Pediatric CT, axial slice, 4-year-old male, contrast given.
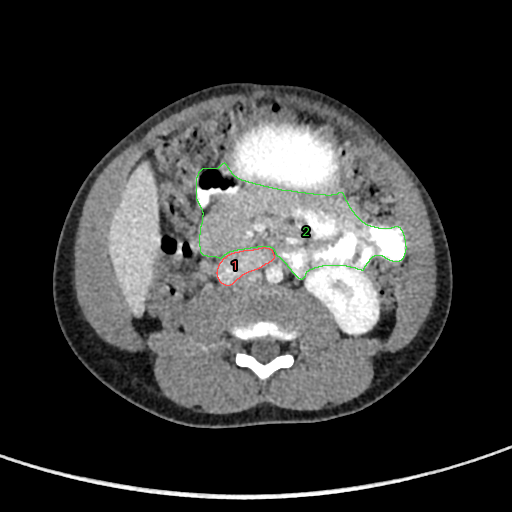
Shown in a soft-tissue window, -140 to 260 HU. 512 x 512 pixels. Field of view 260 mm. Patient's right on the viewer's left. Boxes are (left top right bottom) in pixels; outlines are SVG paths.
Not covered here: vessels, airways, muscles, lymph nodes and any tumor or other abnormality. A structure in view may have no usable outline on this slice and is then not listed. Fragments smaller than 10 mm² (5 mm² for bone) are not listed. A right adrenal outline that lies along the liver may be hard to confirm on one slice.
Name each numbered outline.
1: duodenum
2: small intestine
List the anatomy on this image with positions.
The liver is at outline M145 161L149 165L155 188L158 237L142 311L136 316L122 293L114 271L109 232L129 178Z. Stomach at outline M274 118L294 120L327 137L344 168V178L337 191L312 192L267 185L240 177L230 168L227 156L235 136L253 122Z. Duodenum at outline M262 247L272 250L274 258L271 261L257 269L243 274L230 285H225L219 281L216 272L218 265L223 258L234 252L252 250Z. Small intestine: outline M224 162L235 176L256 184L314 194L342 192L351 209L366 224L379 228L400 227L406 246L403 258L392 261L375 255L363 270L345 265H323L310 269L300 279L269 246L238 249L221 258L203 255L199 246L203 213L196 199V177L202 168H217Z. The large intestine is at outline M263 98L280 100L321 114L353 134L383 171L395 202L397 219L393 225L382 227L363 220L355 212L343 190L346 179L343 159L323 131L290 117H265L251 121L232 137L225 158L217 166L201 167L195 175L194 197L201 211L197 247L204 257L218 260L216 282L200 287L187 301L182 324L168 330L144 309L159 242V205L151 166L152 153L167 137L197 118Z; outline M375 257L383 258L389 262L406 263L399 297L394 308L386 314L382 312L381 301L376 284L365 272L368 264Z. The left kidney is at outline M324 267L351 268L363 273L371 280L379 299V315L368 331L357 335L343 331L329 308L306 288L307 274Z. Skeleton: outline M259 322L272 323L281 332L287 334L294 332V336L286 339L268 333L265 335L248 337L245 339L237 336L234 333V329L236 328H247Z; outline M238 353H244L246 355H249L262 365H265L278 356L283 355H290L293 358V363L287 368H278L267 377L261 378L249 367L240 366L236 363L235 359Z. Outer skin contour: outline M230 82L303 86L345 103L376 128L402 156L422 182L437 210L451 260V301L445 324L431 350L403 381L371 405L354 413L317 422L243 427H192L168 421L134 405L97 379L73 352L58 322L53 296L56 248L70 205L90 171L115 144L155 112L188 94Z.